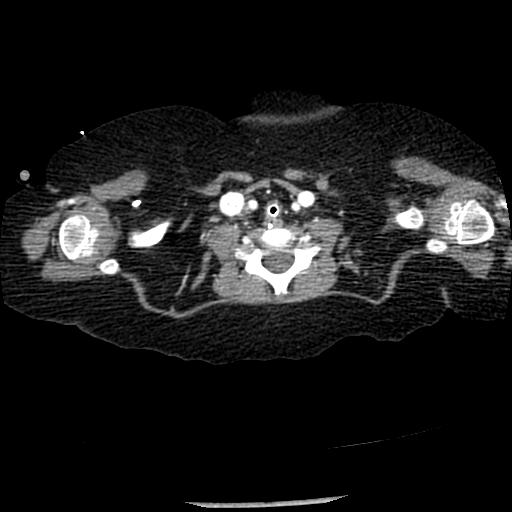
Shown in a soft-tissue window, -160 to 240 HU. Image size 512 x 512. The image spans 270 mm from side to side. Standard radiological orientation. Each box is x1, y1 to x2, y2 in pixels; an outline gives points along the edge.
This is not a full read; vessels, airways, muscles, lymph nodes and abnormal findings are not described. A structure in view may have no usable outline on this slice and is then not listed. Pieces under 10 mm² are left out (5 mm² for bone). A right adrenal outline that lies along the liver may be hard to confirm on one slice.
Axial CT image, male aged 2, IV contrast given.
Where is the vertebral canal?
At x1=263 y1=252 x2=294 y2=272.
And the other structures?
Esophagus: x1=264 y1=218 x2=283 y2=228
Bone: x1=60 y1=216 x2=97 y2=258; x1=100 y1=260 x2=117 y2=273; outline [166, 222, 167, 225, 161, 238, 151, 245, 135, 245, 130, 239, 133, 232, 141, 234]; outline [314, 246, 318, 247, 319, 249, 312, 256, 309, 265, 289, 280, 285, 288, 285, 293, 280, 292, 277, 294, 274, 287, 267, 280, 258, 275, 249, 273, 246, 270, 247, 260, 236, 255, 238, 250, 246, 254, 251, 254, 256, 249, 258, 249, 262, 252, 260, 258, 261, 265, 273, 274, 282, 274, 292, 266, 295, 260, 295, 249, 312, 248]; x1=262 y1=228 x2=293 y2=246; x1=396 y1=208 x2=422 y2=227; x1=428 y1=240 x2=445 y2=251; x1=445 y1=200 x2=493 y2=243
Body surface (skin): outline [275, 90, 307, 92, 345, 103, 390, 102, 414, 107, 445, 120, 479, 144, 493, 163, 510, 210, 510, 299, 501, 314, 490, 320, 449, 315, 400, 339, 353, 337, 303, 359, 207, 363, 114, 345, 67, 325, 24, 315, 3, 299, 1, 212, 18, 188, 42, 185, 46, 181, 47, 166, 57, 151, 93, 128, 133, 112, 181, 105, 228, 116, 257, 97]